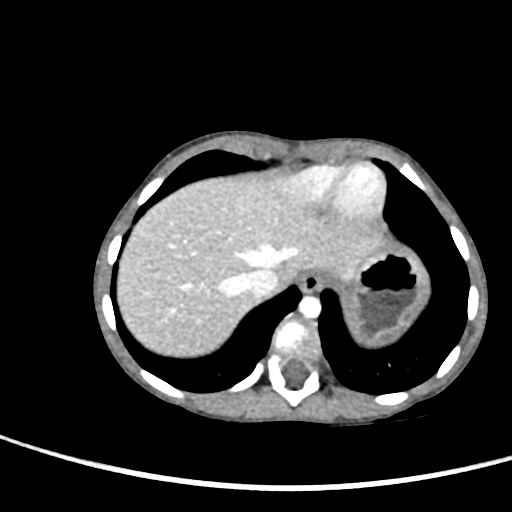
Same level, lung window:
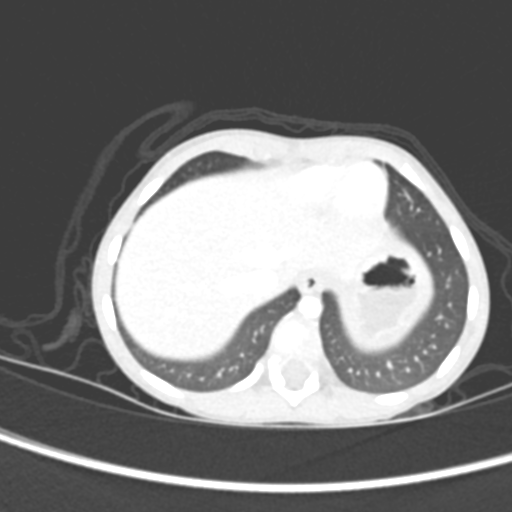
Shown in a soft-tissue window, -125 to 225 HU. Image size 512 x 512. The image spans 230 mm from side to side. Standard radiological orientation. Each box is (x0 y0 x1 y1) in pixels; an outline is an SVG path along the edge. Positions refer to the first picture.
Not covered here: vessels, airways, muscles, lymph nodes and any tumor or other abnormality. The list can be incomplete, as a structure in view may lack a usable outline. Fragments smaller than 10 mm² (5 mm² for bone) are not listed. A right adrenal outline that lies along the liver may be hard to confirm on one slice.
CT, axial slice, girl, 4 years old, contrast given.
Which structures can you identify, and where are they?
Liver: outline M246 173L269 177L286 199L296 206L312 209L327 205L347 220L372 224L380 232L383 243L345 279L316 267L302 270L280 290L247 309L226 338L210 351L172 354L151 349L130 330L118 300L120 265L132 231L154 206L176 190L196 182Z
Right lung: outline M289 288H296L300 294L299 300L273 326L265 352L248 374L222 389L193 391L169 383L136 360L120 332L121 323L141 349L158 358L182 362L207 360L224 349L252 311Z; outline M213 150L242 156L258 165L256 167H244L234 171L214 173L212 175L192 179L172 189L148 205L151 198L159 188L185 162L205 152H211Z
Heart: outline M352 160H367L383 173L385 196L379 213L373 217L351 219L328 203L311 207L299 205L289 199L280 188V178L294 170L312 165H336Z
Spinal canal: outline M292 358L300 360L305 365L308 371V374L303 380L302 386L299 388H289L286 384V380L281 373V370L284 365Z
Esophagus: (298 271 322 293)
Left lung: outline M379 163L392 166L420 190L437 211L465 265L468 285L463 330L438 367L426 379L405 389L371 393L349 387L341 381L324 352L320 336V317L324 309L322 294L329 291L335 297L345 335L354 348L366 354L397 346L424 315L434 295V282L426 262L385 216L388 175Z
Stomach: outline M395 243L407 247L417 256L427 273L431 290L415 319L398 339L385 345L363 346L354 339L345 319L348 285L368 256Z
Bones: (102 296 115 327); (108 237 120 262); (139 179 160 202); (142 372 180 397); (234 365 262 390); outline M272 357H276L278 359L279 371L283 378L284 385L288 390L297 391L301 389L307 379L313 373L317 376L316 389L295 404L289 402L272 385L268 367V363Z; outline M291 322L299 324L305 330V334L293 347L287 349L279 347L276 344L277 335L286 324Z; (377 392 405 405); (401 165 421 185); (439 348 459 375); (451 228 468 257); (468 288 477 317)
Skin surface: outline M230 131L260 132L296 139L366 138L401 151L423 170L467 233L481 267L486 291V313L479 341L466 364L446 386L393 417L376 423L322 426L286 421L250 425L201 417L154 394L125 369L107 342L96 309L95 269L104 238L123 207L166 157L191 142Z